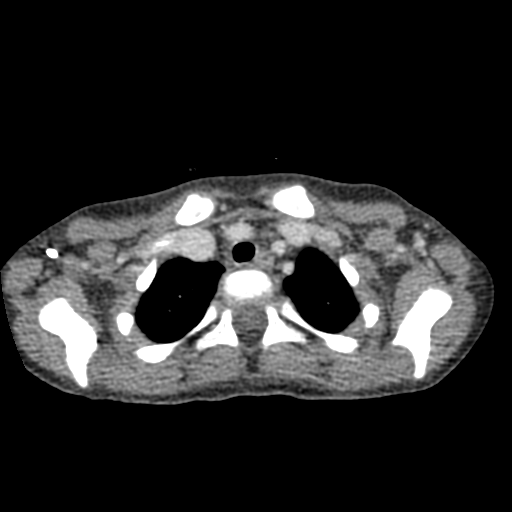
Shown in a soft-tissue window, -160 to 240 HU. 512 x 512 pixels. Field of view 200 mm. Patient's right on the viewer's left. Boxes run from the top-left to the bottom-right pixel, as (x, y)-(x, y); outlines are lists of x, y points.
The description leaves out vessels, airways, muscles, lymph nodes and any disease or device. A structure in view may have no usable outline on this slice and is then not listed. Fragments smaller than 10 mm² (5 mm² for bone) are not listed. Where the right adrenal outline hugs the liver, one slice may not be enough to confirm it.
Pediatric CT, axial slice, female, 3 years old, IV and oral contrast given.
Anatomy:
The right lung is at outline (179, 258) (195, 263) (216, 262) (223, 270) (203, 315) (196, 324) (178, 339) (157, 341) (138, 324) (136, 312) (142, 297) (162, 266); about 7.4 cm² on this slice. The spinal canal is at (234, 309)-(264, 337). Esophagus: (255, 248)-(275, 270). Left lung at outline (307, 249) (319, 252) (331, 262) (345, 279) (357, 304) (354, 317) (338, 331) (324, 331) (309, 323) (284, 287) (285, 279) (296, 270) (298, 257); about 6.0 cm² on this slice. Skeleton: outline (57, 298) (65, 299) (73, 311) (92, 328) (96, 336) (96, 346) (85, 364) (87, 381) (84, 386) (80, 385) (76, 380) (68, 365) (64, 341) (57, 334) (43, 328) (40, 324) (40, 310); (117, 313)-(132, 335); (136, 262)-(156, 290); (138, 344)-(172, 362); (176, 194)-(213, 225); outline (212, 306) (214, 307) (216, 312) (215, 317) (191, 335) (189, 333) (190, 330) (201, 322) (208, 310); outline (226, 310) (229, 310) (231, 316) (230, 322) (237, 339) (236, 343) (234, 345) (227, 343) (216, 343) (214, 345) (207, 347) (197, 347) (198, 342) (218, 325) (221, 320) (222, 314); (225, 270)-(270, 298); outline (269, 306) (276, 311) (277, 316) (283, 323) (287, 327) (298, 332) (304, 339) (304, 341) (289, 340) (273, 342) (269, 344) (264, 343) (263, 336) (268, 326) (267, 308); (273, 185)-(313, 217); outline (285, 303) (287, 303) (307, 325) (315, 330) (326, 334) (337, 334) (349, 337) (355, 341) (356, 345) (349, 352) (341, 352) (332, 349) (320, 335) (312, 332) (311, 333) (302, 325) (283, 314) (282, 306); (340, 259)-(359, 285); (363, 304)-(378, 327); outline (430, 288) (446, 293) (451, 299) (451, 304) (447, 311) (430, 328) (430, 349) (424, 373) (420, 377) (416, 377) (414, 375) (416, 366) (413, 354) (407, 347) (401, 344) (395, 344) (393, 340) (408, 312) (419, 297). Outer skin contour: outline (268, 172) (307, 174) (386, 188) (438, 220) (477, 256) (489, 273) (493, 301) (481, 334) (449, 373) (424, 389) (371, 399) (316, 401) (292, 397) (235, 397) (146, 405) (67, 393) (49, 385) (28, 368) (1, 309) (5, 305) (0, 272) (1, 262) (25, 242) (61, 218) (92, 204) (138, 196) (206, 176).